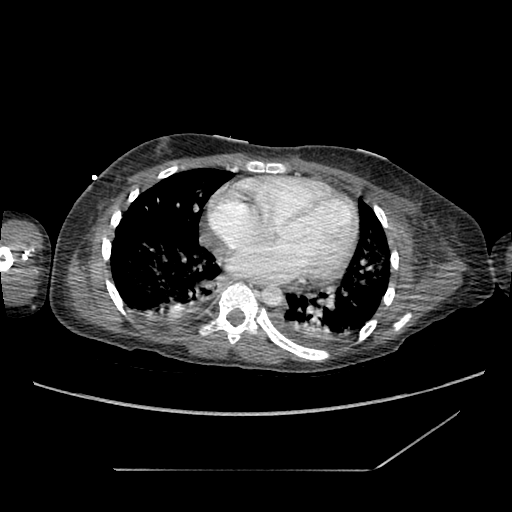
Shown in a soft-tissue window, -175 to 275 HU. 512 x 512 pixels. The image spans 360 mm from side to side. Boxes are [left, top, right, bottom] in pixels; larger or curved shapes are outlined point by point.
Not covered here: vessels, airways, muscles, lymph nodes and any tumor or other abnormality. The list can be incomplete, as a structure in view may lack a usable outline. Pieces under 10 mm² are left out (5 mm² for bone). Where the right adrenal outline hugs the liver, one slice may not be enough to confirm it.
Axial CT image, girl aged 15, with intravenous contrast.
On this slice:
Right lung: outline 208,167 224,169 233,175 209,197 199,221 199,242 214,257 219,272 211,279 197,283 182,300 170,300 148,309 128,306 114,283 110,268 112,242 123,213 143,191 160,180 181,171; 55.4 cm². Right breast at outline 173,134 208,135 214,138 216,144 210,151 171,159 125,177 120,177 115,173 114,166 122,156 147,142; 11.4 cm². The heart is at outline 251,174 314,178 333,184 350,196 358,215 358,238 349,264 337,281 320,287 294,287 240,277 219,264 202,237 204,207 223,184; 73.3 cm². The spinal canal is at [227, 309, 244, 323]. Esophagus: [254, 282, 265, 288]. The left breast is at outline 321,146 354,148 376,154 412,175 418,182 420,191 414,197 401,195 353,173 324,163 315,156 315,150; 12.9 cm². The left lung is at outline 360,201 371,208 385,234 389,249 387,287 374,313 360,327 333,331 323,321 324,311 335,307 337,292 358,244; 22.1 cm². Bones: [1, 246, 14, 271]; [101, 238, 110, 259]; outline 106,280 110,282 116,289 122,302 122,309 125,313 122,313 117,308 111,298 106,286; [110, 210, 120, 226]; [128, 189, 138, 201]; [158, 166, 177, 178]; outline 237,283 246,286 254,295 258,309 253,318 254,321 263,308 272,325 284,337 305,348 322,350 327,356 320,360 300,357 275,343 257,321 255,323 257,326 255,333 245,329 233,343 230,342 228,333 224,329 217,329 218,325 216,323 211,325 210,330 205,330 207,333 202,334 201,331 205,330 203,328 214,322 219,315 219,302 222,292 229,286 with a hole 234,307 239,307 246,317 236,327 232,326 225,318 226,314; [248, 161, 284, 173]; [360, 320, 376, 340]; [374, 206, 388, 227]; [383, 287, 394, 305]; [390, 251, 398, 268]; [394, 314, 410, 329]. Skin surface at outline 174,134 226,136 261,146 338,146 382,156 465,211 489,241 510,237 510,285 477,305 455,311 421,329 388,355 315,373 199,365 143,349 125,349 71,331 46,307 22,317 12,315 1,296 2,218 10,212 21,212 54,235 98,174 131,149.